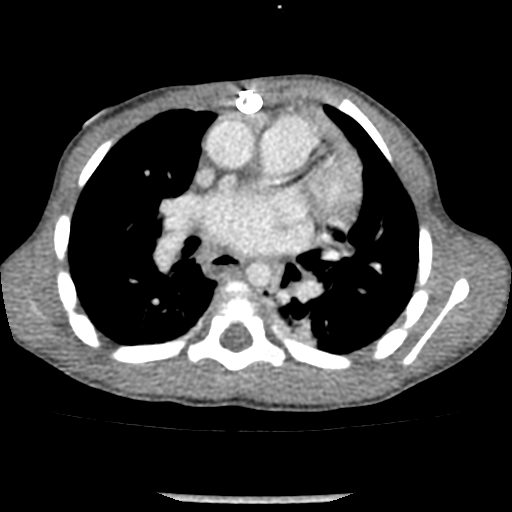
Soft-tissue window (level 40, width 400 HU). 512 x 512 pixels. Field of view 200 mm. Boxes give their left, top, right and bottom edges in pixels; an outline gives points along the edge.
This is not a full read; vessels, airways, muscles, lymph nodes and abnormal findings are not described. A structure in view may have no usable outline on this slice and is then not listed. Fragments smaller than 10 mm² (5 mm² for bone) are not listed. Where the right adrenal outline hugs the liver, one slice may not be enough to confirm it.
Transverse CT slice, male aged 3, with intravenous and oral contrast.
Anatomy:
Right lung: outline (170, 110) (209, 112) (214, 117) (199, 141) (197, 165) (188, 186) (177, 195) (163, 197) (157, 205) (154, 223) (160, 232) (155, 239) (151, 259) (156, 269) (169, 279) (178, 266) (191, 260) (203, 277) (214, 285) (207, 306) (182, 333) (160, 341) (122, 343) (100, 330) (82, 305) (68, 253) (72, 219) (86, 184) (107, 154) (140, 125)
Heart: outline (292, 103) (319, 107) (356, 154) (362, 195) (354, 220) (333, 239) (292, 254) (243, 253) (204, 237) (190, 218) (188, 190) (198, 168) (206, 130) (228, 113) (250, 113)
Esophagus: left=204, top=251, right=243, bottom=277
Spinal canal: left=222, top=324, right=250, bottom=351
Left lung: outline (328, 107) (348, 116) (370, 138) (407, 195) (417, 224) (417, 262) (407, 301) (375, 338) (348, 351) (326, 348) (314, 333) (309, 305) (330, 292) (336, 283) (319, 277) (314, 266) (305, 265) (300, 260) (308, 253) (315, 253) (318, 260) (328, 264) (323, 269) (325, 276) (335, 264) (351, 260) (359, 252) (350, 241) (349, 234) (364, 205) (364, 161) (357, 146) (327, 113) with a hole (382, 216) (384, 217) (384, 232) (372, 244) (371, 240) with a hole (371, 258) (384, 264) (382, 276) (365, 264)
Bones: left=54, top=216, right=69, bottom=258; outline (61, 272) (64, 272) (69, 276) (74, 286) (75, 303) (72, 308) (72, 311) (78, 315) (84, 316) (89, 321) (98, 342) (96, 346) (92, 346) (82, 340) (75, 333) (70, 323) (69, 313) (65, 308) (58, 291) (58, 276); outline (106, 142) (110, 142) (106, 152) (88, 178) (82, 185) (80, 185) (79, 177) (82, 170) (98, 148); left=114, top=341, right=184, bottom=363; outline (236, 296) (245, 298) (252, 304) (252, 314) (262, 321) (265, 338) (283, 352) (284, 357) (280, 365) (258, 360) (240, 369) (232, 370) (211, 357) (203, 357) (196, 361) (190, 359) (188, 354) (190, 346) (206, 338) (213, 318) (222, 315) (223, 304) with a hole (236, 320) (244, 323) (253, 338) (250, 347) (237, 353) (221, 347) (218, 341) (223, 330) (231, 321); left=226, top=282, right=247, bottom=292; left=235, top=89, right=262, bottom=112; outline (285, 338) (308, 345) (316, 350) (328, 354) (343, 357) (349, 362) (349, 364) (344, 368) (324, 368) (305, 361) (301, 361) (292, 355) (284, 342); outline (345, 99) (352, 103) (376, 129) (386, 145) (390, 155) (390, 159) (384, 154) (363, 126) (351, 115) (339, 108) (340, 104); outline (420, 290) (423, 290) (427, 294) (426, 305) (420, 316) (411, 326) (405, 330) (406, 335) (402, 342) (390, 354) (382, 358) (375, 357) (379, 341) (392, 330) (401, 329) (404, 326) (407, 319) (407, 307) (415, 293); outline (462, 278) (468, 284) (468, 292) (466, 296) (447, 311) (422, 345) (414, 359) (410, 363) (404, 363) (404, 359) (429, 329) (445, 307) (456, 282); left=419, top=229, right=432, bottom=284
Skin surface: outline (280, 74) (312, 74) (339, 80) (388, 109) (425, 149) (441, 199) (451, 216) (510, 256) (506, 303) (510, 307) (485, 342) (451, 367) (389, 399) (320, 413) (193, 407) (130, 399) (77, 381) (28, 351) (14, 335) (1, 308) (5, 304) (0, 282) (1, 260) (35, 226) (48, 200) (60, 159) (81, 127) (104, 108) (149, 91)